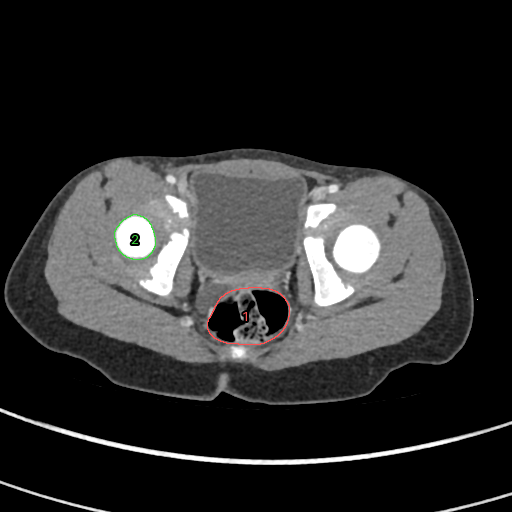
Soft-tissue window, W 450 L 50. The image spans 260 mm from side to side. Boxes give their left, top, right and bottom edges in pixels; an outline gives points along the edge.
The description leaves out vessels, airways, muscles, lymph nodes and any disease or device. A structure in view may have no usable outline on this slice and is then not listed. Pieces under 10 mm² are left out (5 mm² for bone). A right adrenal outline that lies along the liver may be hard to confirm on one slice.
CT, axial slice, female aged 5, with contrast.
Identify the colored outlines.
1: rectum
2: right femoral head
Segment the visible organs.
| Structure | Location |
|---|---|
| Right femoral head | left=114, top=214, right=155, bottom=259 |
| Urinary bladder | outline (201, 169) (254, 175) (299, 175) (305, 179) (307, 190) (297, 249) (293, 262) (287, 268) (253, 271) (231, 278) (214, 277) (200, 269) (192, 254) (195, 202) (189, 180) (194, 172) |
| Rectum | outline (248, 287) (269, 288) (285, 298) (289, 305) (289, 316) (285, 327) (277, 336) (260, 344) (226, 343) (214, 338) (207, 329) (207, 321) (217, 301) (231, 290) |
| Uterus and cervix | left=235, top=272, right=276, bottom=286 |
| Left femoral head | left=333, top=224, right=379, bottom=273 |
| Other bones | outline (184, 229) (186, 229) (188, 232) (187, 244) (175, 269) (170, 291) (166, 295) (160, 295) (145, 288) (140, 283) (140, 281) (145, 281) (147, 279) (150, 280) (152, 278) (150, 269) (157, 262) (158, 255) (164, 246) (171, 240) (171, 235) (175, 232) (181, 234); left=166, top=195, right=187, bottom=217; left=232, top=348, right=244, bottom=356; outline (308, 236) (314, 238) (320, 237) (323, 240) (325, 258) (331, 264) (344, 286) (347, 287) (349, 285) (353, 288) (353, 291) (347, 297) (325, 306) (316, 303) (314, 277) (304, 247) (304, 239); left=305, top=204, right=335, bottom=228 |
| Outer skin contour | outline (241, 148) (272, 150) (328, 164) (381, 170) (414, 184) (434, 198) (455, 229) (471, 281) (473, 315) (469, 333) (460, 349) (440, 363) (402, 367) (372, 391) (355, 399) (269, 405) (231, 397) (181, 399) (123, 387) (82, 361) (43, 346) (16, 321) (1, 294) (6, 276) (45, 208) (75, 175) (94, 164) (117, 157) (189, 156) |